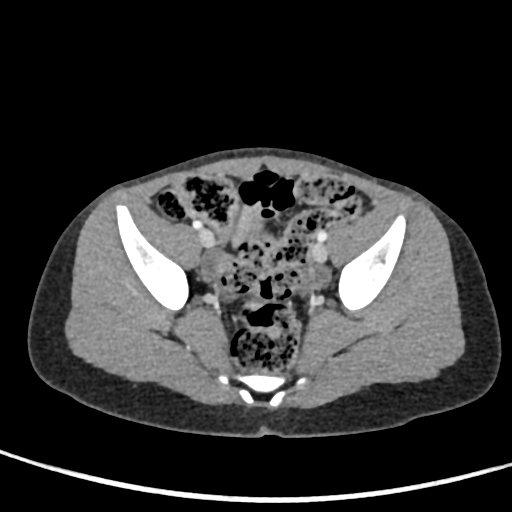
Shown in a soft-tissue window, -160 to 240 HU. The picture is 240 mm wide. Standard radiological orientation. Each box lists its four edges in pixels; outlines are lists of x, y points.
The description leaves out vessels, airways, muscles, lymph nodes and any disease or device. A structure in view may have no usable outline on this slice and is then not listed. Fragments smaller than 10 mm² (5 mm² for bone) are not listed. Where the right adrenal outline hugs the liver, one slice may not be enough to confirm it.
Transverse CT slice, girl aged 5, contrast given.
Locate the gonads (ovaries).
At left=200, top=247, right=222, bottom=281; left=312, top=264, right=332, bottom=288.
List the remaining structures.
- Small intestine: outline (263, 168) (293, 179) (292, 194) (295, 205) (266, 226) (252, 231) (233, 245) (231, 239) (238, 224) (241, 208) (238, 183)
- Large intestine: outline (191, 174) (220, 175) (232, 182) (238, 197) (238, 211) (234, 227) (226, 241) (221, 240) (200, 218) (176, 221) (159, 213) (157, 197) (160, 191) (169, 183); outline (322, 173) (336, 175) (357, 187) (363, 203) (360, 214) (353, 221) (335, 224) (316, 234) (310, 251) (311, 259) (304, 269) (309, 286) (307, 294) (303, 299) (295, 296) (287, 302) (294, 311) (292, 318) (269, 328) (242, 323) (217, 288) (217, 275) (224, 253) (232, 251) (256, 232) (280, 236) (286, 222) (305, 208) (296, 199) (296, 182) (304, 176)
- Rectum: outline (288, 321) (296, 321) (301, 327) (297, 358) (289, 373) (245, 373) (237, 368) (230, 352) (230, 339) (237, 331) (244, 328) (271, 330)
- Bones: outline (119, 205) (127, 208) (133, 223) (146, 241) (179, 266) (185, 274) (188, 293) (185, 302) (179, 309) (170, 309) (159, 302) (145, 286) (131, 264) (119, 232) (116, 208); left=220, top=376, right=227, bottom=383; left=240, top=375, right=283, bottom=391; left=240, top=390, right=252, bottom=403; left=270, top=392, right=284, bottom=405; outline (399, 216) (402, 216) (405, 221) (405, 229) (391, 273) (369, 303) (355, 310) (349, 309) (344, 305) (339, 294) (339, 280) (342, 270) (377, 242)
- Skin surface: outline (235, 148) (283, 148) (323, 156) (406, 186) (445, 212) (471, 242) (495, 308) (501, 354) (497, 374) (490, 387) (462, 407) (389, 429) (328, 437) (284, 438) (220, 437) (151, 427) (89, 408) (48, 385) (30, 360) (27, 332) (40, 277) (65, 228) (91, 201) (117, 184) (198, 156)